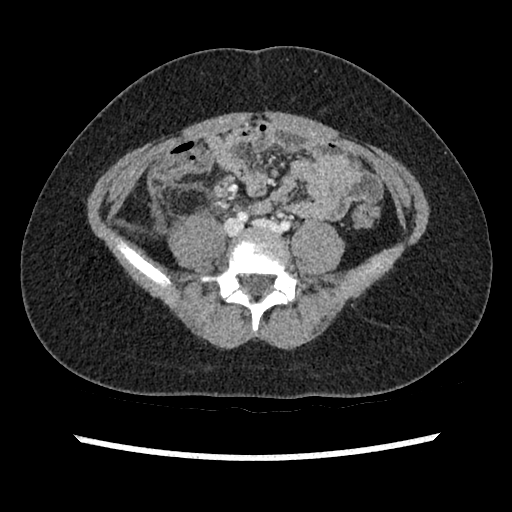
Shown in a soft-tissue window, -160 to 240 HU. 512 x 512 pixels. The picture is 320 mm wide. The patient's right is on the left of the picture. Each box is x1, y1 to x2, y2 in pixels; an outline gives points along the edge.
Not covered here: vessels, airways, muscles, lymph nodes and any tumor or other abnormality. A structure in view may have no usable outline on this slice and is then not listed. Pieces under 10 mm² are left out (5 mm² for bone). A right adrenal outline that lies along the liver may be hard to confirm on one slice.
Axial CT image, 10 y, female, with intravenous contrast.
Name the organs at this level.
Small intestine and large intestine.
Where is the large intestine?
At x1=148 y1=137 x2=214 y2=182; x1=351 y1=203 x2=381 y2=229; 10.6 cm².
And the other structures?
Small intestine: outline [254, 123, 275, 124, 350, 151, 370, 174, 380, 178, 383, 185, 380, 201, 354, 201, 337, 221, 303, 217, 279, 208, 251, 215, 246, 206, 266, 198, 278, 186, 291, 162, 309, 155, 305, 149, 285, 149, 277, 144, 258, 152, 245, 148, 249, 165, 263, 172, 266, 180, 265, 194, 251, 196, 241, 180, 217, 164, 205, 139]; 38.4 cm²
Bones: outline [122, 245, 125, 245, 134, 251, 145, 261, 152, 265, 162, 273, 168, 279, 169, 282, 163, 285, 153, 280, 142, 272, 131, 263, 121, 251, 119, 247]; outline [243, 241, 254, 244, 262, 254, 276, 260, 283, 266, 283, 270, 296, 281, 293, 298, 286, 303, 277, 303, 267, 308, 261, 314, 255, 330, 252, 327, 251, 310, 243, 304, 226, 301, 220, 292, 220, 285, 216, 279, 228, 270, 234, 249] with a hole [238, 273, 275, 274, 277, 276, 273, 286, 275, 289, 260, 302, 250, 303, 248, 296, 238, 288, 239, 285, 235, 277]
Skin surface: outline [275, 46, 312, 48, 359, 66, 407, 102, 451, 151, 477, 195, 491, 248, 491, 284, 485, 309, 475, 330, 452, 355, 418, 380, 396, 391, 371, 397, 284, 400, 204, 395, 143, 396, 106, 389, 76, 375, 59, 362, 36, 335, 26, 314, 20, 283, 24, 234, 52, 170, 86, 126, 124, 89, 153, 69, 202, 50]